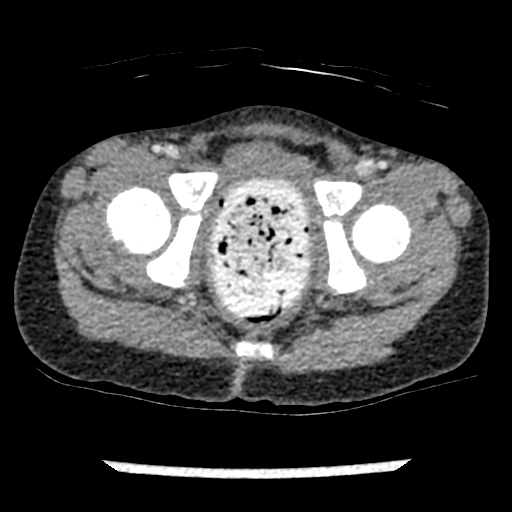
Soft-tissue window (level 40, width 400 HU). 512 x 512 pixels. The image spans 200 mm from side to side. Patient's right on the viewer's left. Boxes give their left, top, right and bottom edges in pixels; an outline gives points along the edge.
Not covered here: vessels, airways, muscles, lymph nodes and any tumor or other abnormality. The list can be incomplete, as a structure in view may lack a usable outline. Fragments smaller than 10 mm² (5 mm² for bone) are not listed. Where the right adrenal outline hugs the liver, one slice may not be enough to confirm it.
Axial CT, 4 y, girl, IV contrast given.
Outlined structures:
Urinary bladder at outline (253, 141) (269, 142) (304, 156) (309, 163) (307, 172) (301, 176) (279, 174) (226, 175) (221, 165) (225, 151) (234, 144). Rectum: outline (252, 176) (282, 177) (299, 185) (309, 202) (314, 225) (315, 257) (307, 299) (286, 325) (268, 331) (245, 329) (225, 318) (212, 300) (206, 277) (206, 245) (216, 198) (231, 182). The right femoral head is at outline (136, 188) (145, 189) (155, 194) (165, 206) (170, 219) (170, 229) (165, 240) (148, 252) (133, 251) (121, 240) (117, 240) (113, 236) (107, 220) (108, 207) (112, 200) (122, 192). The left femoral head is at outline (377, 205) (387, 205) (399, 210) (405, 217) (409, 227) (409, 239) (404, 249) (393, 259) (381, 262) (365, 257) (356, 248) (353, 240) (353, 228) (356, 222) (365, 212). Other bones: outline (198, 213) (201, 220) (192, 244) (188, 273) (183, 280) (184, 284) (173, 287) (154, 281) (148, 275) (146, 266) (149, 262) (159, 257) (173, 241) (180, 220) (186, 215) (195, 215); left=169, top=172, right=217, bottom=211; left=236, top=342, right=272, bottom=357; left=314, top=181, right=361, bottom=216; outline (327, 220) (335, 220) (341, 224) (351, 254) (356, 264) (363, 271) (366, 279) (365, 285) (359, 289) (339, 293) (328, 284) (330, 263) (324, 232) (324, 222). Skin surface at outline (257, 105) (302, 110) (374, 140) (430, 158) (454, 172) (474, 192) (489, 225) (489, 286) (483, 329) (467, 358) (443, 375) (393, 393) (361, 401) (311, 407) (281, 406) (264, 398) (251, 402) (238, 396) (223, 402) (203, 402) (176, 394) (153, 395) (73, 379) (40, 361) (29, 349) (18, 327) (13, 291) (32, 212) (55, 171) (80, 151) (112, 136) (183, 124).